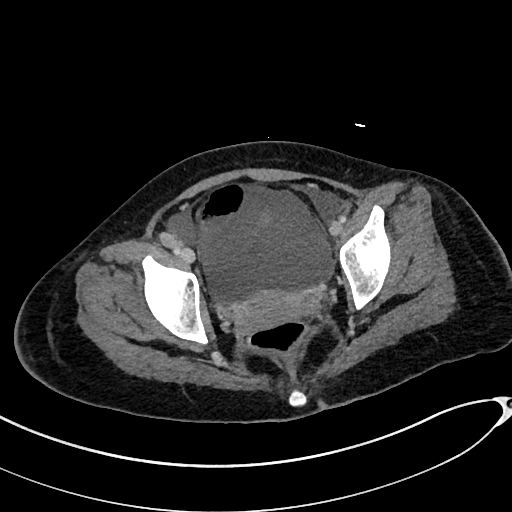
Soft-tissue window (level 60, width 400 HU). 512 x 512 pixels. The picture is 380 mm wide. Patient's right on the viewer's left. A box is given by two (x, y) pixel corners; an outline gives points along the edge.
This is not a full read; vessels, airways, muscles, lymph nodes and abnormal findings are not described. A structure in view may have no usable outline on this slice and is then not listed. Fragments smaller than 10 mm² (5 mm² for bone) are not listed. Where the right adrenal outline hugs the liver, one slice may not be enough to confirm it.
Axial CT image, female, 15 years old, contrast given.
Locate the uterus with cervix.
At (239, 288)-(297, 321).
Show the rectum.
At (247, 319)-(309, 370).
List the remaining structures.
- Small bowel: outline (227, 182) (253, 182) (264, 189) (274, 210) (273, 219) (267, 229) (224, 249) (204, 251) (196, 245) (182, 242) (167, 228) (169, 217) (197, 208) (212, 188)
- Bone: outline (148, 255) (163, 266) (189, 272) (196, 277) (199, 287) (200, 318) (207, 338) (206, 343) (185, 339) (172, 333) (152, 313) (145, 298) (145, 275) (142, 265) (142, 261); (290, 392)-(305, 404); outline (375, 205) (383, 210) (383, 228) (388, 239) (390, 260) (379, 291) (358, 309) (355, 306) (339, 253) (341, 247) (364, 227)
- Body surface (skin): outline (268, 140) (310, 144) (384, 166) (419, 172) (458, 192) (477, 213) (510, 261) (510, 345) (446, 363) (381, 393) (341, 407) (275, 423) (188, 423) (130, 415) (74, 401) (49, 388) (26, 370) (16, 352) (14, 328) (26, 297) (47, 271) (134, 193) (174, 164) (208, 150)